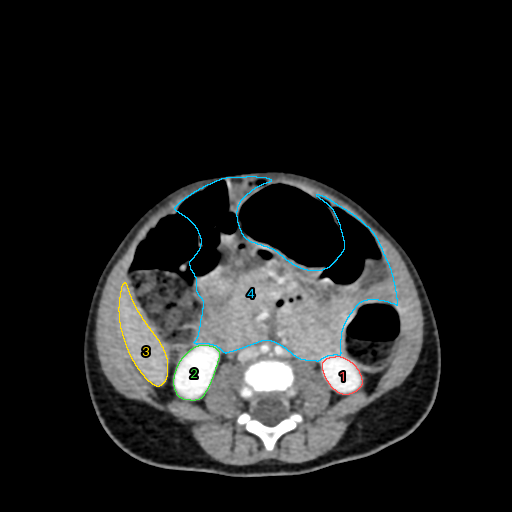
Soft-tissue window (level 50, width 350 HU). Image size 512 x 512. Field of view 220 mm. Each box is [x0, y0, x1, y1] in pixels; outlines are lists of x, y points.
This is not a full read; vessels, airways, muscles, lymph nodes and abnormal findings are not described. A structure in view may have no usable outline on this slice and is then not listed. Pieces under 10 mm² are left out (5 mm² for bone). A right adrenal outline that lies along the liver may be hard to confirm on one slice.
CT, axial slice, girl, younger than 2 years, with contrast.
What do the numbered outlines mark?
1: left kidney
2: right kidney
3: liver
4: small bowel
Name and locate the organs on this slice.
- Liver: outline 124,282 137,310 159,340 165,352 167,376 165,381 159,386 152,384 144,377 135,365 126,347 120,328 118,311 121,286; area 4.7 cm²
- Large bowel: outline 169,211 183,217 197,233 199,244 187,265 201,303 195,337 172,362 163,342 138,307 126,276 135,248 155,222; outline 276,181 302,188 333,213 342,246 326,266 303,267 275,247 254,241 244,233 239,219 240,205 252,192; outline 372,301 394,306 399,312 402,324 393,361 375,373 369,373 362,369 342,349 343,333 349,319 363,303; area 31.3 cm²
- Right kidney: [173, 345, 219, 400]; area 3.5 cm²
- Small bowel: outline 246,176 266,177 271,181 256,187 240,201 236,215 241,232 250,241 274,249 301,268 326,268 344,248 340,225 333,210 316,194 325,196 355,215 376,236 391,269 397,305 377,299 360,302 343,326 340,355 328,355 318,361 300,359 270,340 226,353 215,345 193,342 198,335 203,301 196,291 196,278 189,261 199,249 201,239 195,226 174,207 194,191 216,180; area 40.5 cm²
- Left kidney: [322, 356, 362, 394]; area 2.2 cm²
- Bone: outline 243,414 248,415 251,420 255,420 262,425 270,428 275,427 284,420 289,419 294,415 298,415 301,419 295,423 295,426 293,428 282,433 275,440 273,447 269,450 266,448 263,440 257,434 249,431 246,428 245,423 240,423 238,421 239,417; [245, 362, 293, 391]
- Body surface (skin): outline 263,173 292,174 339,192 373,218 409,257 429,299 439,336 441,369 431,408 408,435 392,445 359,459 307,473 234,477 166,469 141,461 112,440 96,414 88,391 84,371 84,330 96,285 108,261 132,229 170,194 211,178